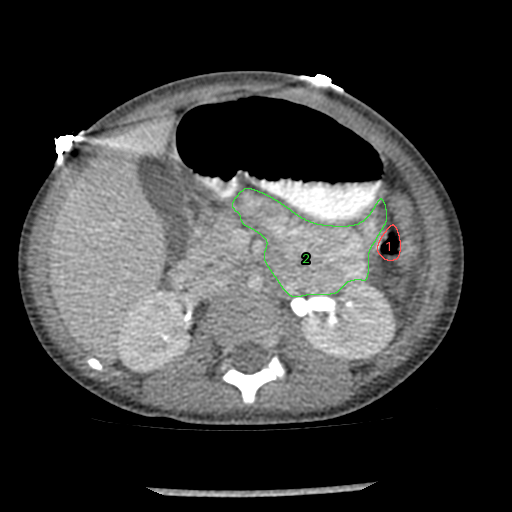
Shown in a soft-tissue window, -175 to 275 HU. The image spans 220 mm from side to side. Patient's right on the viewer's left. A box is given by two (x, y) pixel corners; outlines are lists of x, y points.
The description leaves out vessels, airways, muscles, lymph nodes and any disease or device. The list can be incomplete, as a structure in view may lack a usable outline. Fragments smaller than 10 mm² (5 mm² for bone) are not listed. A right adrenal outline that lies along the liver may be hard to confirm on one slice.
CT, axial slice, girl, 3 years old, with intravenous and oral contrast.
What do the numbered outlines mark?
1: large intestine
2: small intestine
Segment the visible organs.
- Spinal canal: outline (245, 341) (255, 342) (259, 344) (265, 351) (265, 361) (263, 365) (255, 371) (249, 372) (237, 369) (230, 361) (230, 351) (233, 346)
- Liver: outline (167, 115) (173, 120) (164, 149) (159, 153) (142, 155) (135, 169) (137, 184) (162, 224) (164, 255) (161, 278) (156, 287) (134, 300) (126, 310) (116, 334) (117, 359) (106, 361) (86, 351) (75, 340) (56, 305) (49, 271) (54, 224) (77, 179) (105, 145) (137, 126)
- Gallbladder: outline (147, 155) (161, 156) (167, 160) (183, 191) (189, 226) (189, 245) (184, 261) (177, 267) (172, 267) (167, 258) (163, 218) (138, 181) (138, 165) (142, 157)
- Spleen: outline (398, 192) (405, 194) (410, 199) (414, 209) (417, 228) (415, 255) (409, 270) (404, 274) (400, 268) (402, 261) (402, 239) (389, 201) (389, 197)
- Stomach: outline (242, 91) (282, 96) (322, 110) (355, 129) (380, 151) (386, 161) (385, 175) (375, 199) (360, 219) (351, 223) (317, 221) (245, 181) (239, 184) (230, 198) (225, 199) (179, 163) (172, 145) (173, 127) (179, 115) (196, 102)
- Pancreas: outline (212, 208) (224, 208) (232, 211) (237, 216) (239, 226) (229, 234) (229, 242) (236, 252) (247, 255) (247, 259) (244, 262) (237, 265) (227, 263) (201, 243) (198, 234) (199, 221) (202, 216)
- Duodenum: outline (195, 246) (215, 257) (215, 260) (187, 286) (181, 289) (174, 289) (169, 284) (166, 275) (169, 271) (182, 267) (186, 263) (191, 250)
- Small intestine: outline (244, 188) (272, 197) (306, 220) (333, 226) (357, 224) (381, 198) (385, 204) (386, 221) (369, 250) (366, 279) (348, 281) (335, 293) (289, 295) (264, 260) (266, 240) (244, 225) (232, 207) (234, 198)
- Large intestine: outline (392, 224) (396, 227) (399, 235) (400, 251) (396, 259) (387, 260) (384, 259) (378, 253) (377, 245) (383, 233)
- Right kidney: outline (158, 290) (170, 290) (178, 297) (189, 326) (190, 344) (177, 357) (151, 371) (141, 373) (130, 369) (122, 361) (117, 346) (118, 334) (130, 306) (139, 298)
- Left kidney: outline (354, 282) (364, 282) (377, 289) (389, 303) (396, 319) (395, 334) (390, 342) (375, 355) (362, 359) (341, 358) (318, 350) (307, 341) (301, 328) (302, 320) (310, 313) (330, 311) (335, 315) (337, 310) (346, 304) (342, 296) (345, 287)
- Bones: (88, 358)-(101, 369); outline (274, 357) (277, 358) (281, 365) (283, 369) (283, 374) (280, 377) (277, 376) (275, 379) (262, 384) (255, 391) (254, 399) (252, 402) (245, 402) (242, 397) (242, 392) (240, 389) (237, 386) (227, 382) (223, 378) (224, 375) (231, 369) (234, 369) (245, 375) (250, 375) (259, 372) (266, 368)
- Skin surface: outline (230, 71) (310, 75) (331, 81) (385, 118) (412, 143) (440, 180) (457, 215) (463, 241) (463, 277) (457, 307) (445, 335) (430, 356) (396, 387) (372, 403) (341, 417) (279, 425) (198, 425) (138, 415) (98, 397) (63, 371) (40, 343) (26, 313) (18, 277) (20, 237) (28, 210) (52, 166) (60, 143) (124, 102) (153, 88) (191, 76)